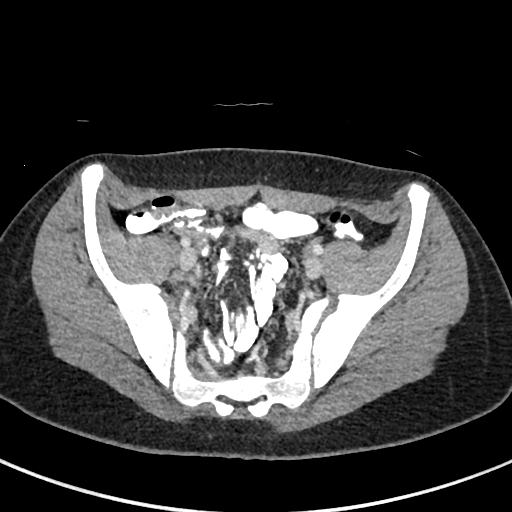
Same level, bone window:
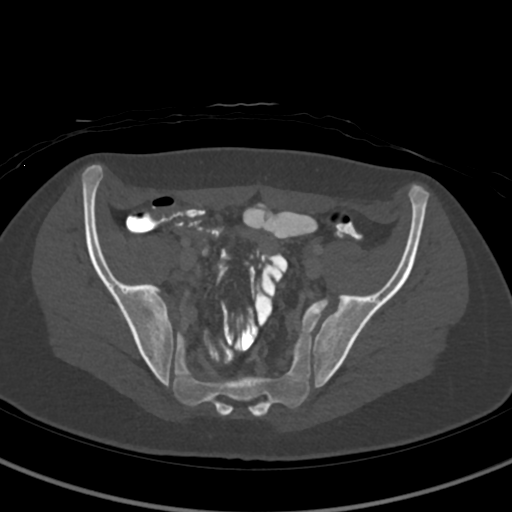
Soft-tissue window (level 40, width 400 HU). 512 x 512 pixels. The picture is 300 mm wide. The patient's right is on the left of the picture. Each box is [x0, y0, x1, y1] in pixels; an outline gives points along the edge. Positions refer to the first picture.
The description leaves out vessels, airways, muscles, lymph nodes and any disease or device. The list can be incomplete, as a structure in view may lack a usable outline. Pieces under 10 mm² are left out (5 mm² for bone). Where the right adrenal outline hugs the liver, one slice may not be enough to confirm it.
CT, axial slice, 12 y, female, with contrast.
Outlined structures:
Small intestine: outline 180,203 204,209 211,217 229,225 240,224 245,208 254,203 263,204 275,212 304,213 317,223 316,230 292,237 283,244 282,252 288,267 275,289 271,313 250,347 226,366 216,366 207,358 200,344 198,329 201,326 217,331 221,328 220,299 225,299 237,310 246,303 250,285 244,265 246,255 240,254 225,280 216,285 207,259 199,256 194,242 160,226 160,214 171,212
Large intestine: outline 162,194 171,194 174,196 176,199 176,204 169,211 162,211 158,215 157,222 159,227 154,231 141,234 129,232 124,224 124,219 127,213 152,198; [324, 210, 364, 242]
Bones: outline 93,164 102,167 103,176 95,196 95,219 108,267 115,278 125,284 153,284 160,290 158,294 167,306 173,337 167,386 155,376 141,356 118,305 89,258 83,217 82,173; outline 413,184 421,186 429,196 410,274 397,292 369,319 342,364 323,385 314,386 314,355 311,352 309,391 295,407 275,402 265,414 255,416 248,407 266,401 268,397 264,393 249,400 233,399 220,393 214,399 233,408 227,415 221,415 210,401 188,405 175,395 174,355 178,332 185,341 186,367 198,381 220,382 247,376 282,377 292,365 292,351 299,337 301,321 312,303 325,298 328,300 310,333 313,344 322,322 337,309 340,294 371,294 390,278 401,258 410,229 408,192
Skin surface: outline 220,147 326,154 418,172 438,183 469,217 510,285 510,397 473,421 419,441 364,453 283,462 164,456 131,451 58,429 1,401 1,230 45,183 84,156